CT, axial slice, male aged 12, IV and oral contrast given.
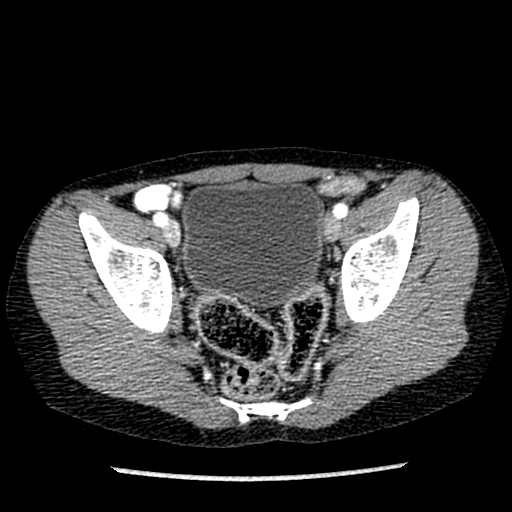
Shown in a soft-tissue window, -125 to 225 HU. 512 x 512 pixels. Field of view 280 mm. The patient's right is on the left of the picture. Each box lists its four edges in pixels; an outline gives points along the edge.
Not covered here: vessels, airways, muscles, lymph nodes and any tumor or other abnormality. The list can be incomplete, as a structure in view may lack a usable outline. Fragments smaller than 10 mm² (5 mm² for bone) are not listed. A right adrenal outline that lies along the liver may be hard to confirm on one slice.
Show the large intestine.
Outline (315, 280) (327, 294) (329, 307) (307, 372) (298, 382) (283, 378) (274, 364) (239, 360) (218, 352) (198, 331) (193, 316) (195, 300) (228, 297) (265, 320) (283, 344) (286, 338) (283, 308); left=315, top=175, right=366, bottom=200; 25.4 cm².
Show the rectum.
At left=220, top=363, right=279, bottom=400; 5.5 cm².
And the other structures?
Small intestine: left=133, top=183, right=183, bottom=212; 3.4 cm²
Urinary bladder: outline (236, 184) (300, 184) (311, 189) (319, 200) (321, 251) (317, 266) (303, 285) (275, 305) (251, 304) (230, 294) (206, 293) (192, 282) (184, 265) (184, 209) (188, 196) (201, 188); 43.6 cm²
Bones: outline (83, 212) (92, 215) (120, 243) (151, 249) (165, 261) (171, 280) (172, 304) (167, 323) (161, 331) (152, 332) (137, 326) (114, 301) (99, 276) (80, 229) (79, 216); outline (220, 399) (228, 400) (238, 404) (260, 404) (264, 402) (275, 402) (290, 405) (306, 399) (309, 399) (311, 402) (305, 406) (290, 410) (282, 420) (278, 419) (278, 415) (276, 413) (270, 416) (265, 414) (249, 412) (246, 414) (248, 419) (243, 422) (240, 420) (238, 413) (232, 407) (223, 403); outline (412, 198) (418, 201) (418, 216) (411, 252) (398, 289) (386, 308) (376, 317) (365, 322) (355, 321) (348, 315) (343, 298) (343, 259) (357, 241) (386, 228) (400, 202)
Skin surface: outline (274, 146) (302, 146) (416, 162) (446, 176) (472, 202) (493, 237) (510, 279) (510, 297) (495, 344) (472, 390) (460, 401) (436, 413) (361, 437) (313, 445) (275, 442) (235, 449) (191, 448) (138, 439) (84, 423) (53, 408) (40, 393) (22, 359) (6, 308) (6, 289) (18, 247) (40, 209) (68, 184) (102, 172) (189, 152)